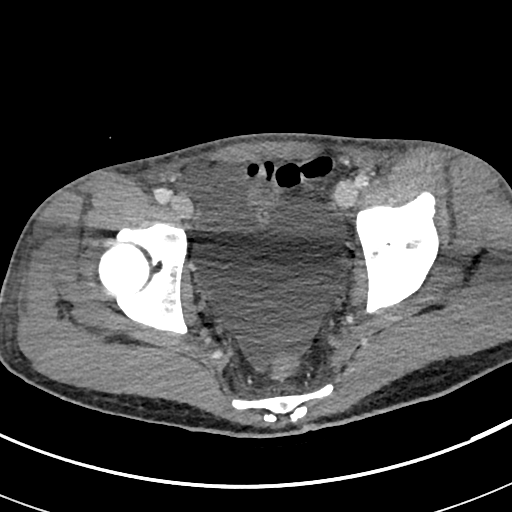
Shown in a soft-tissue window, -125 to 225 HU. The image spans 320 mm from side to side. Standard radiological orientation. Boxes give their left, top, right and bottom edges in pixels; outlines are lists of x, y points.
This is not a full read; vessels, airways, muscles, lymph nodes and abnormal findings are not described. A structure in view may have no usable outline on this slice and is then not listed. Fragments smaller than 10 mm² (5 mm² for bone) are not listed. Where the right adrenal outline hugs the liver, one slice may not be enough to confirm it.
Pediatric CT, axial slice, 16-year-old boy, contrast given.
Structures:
Right femoral head: outline (118, 245) (127, 245) (137, 249) (143, 256) (147, 265) (148, 272) (146, 280) (140, 288) (129, 293) (113, 291) (105, 285) (99, 273) (100, 262) (104, 254) (109, 249)
Small intestine: outline (322, 153) (330, 154) (335, 158) (336, 165) (331, 174) (321, 181) (303, 181) (295, 188) (283, 193) (273, 208) (269, 222) (258, 223) (247, 200) (247, 184) (242, 166) (250, 161) (259, 162) (264, 159) (272, 160) (275, 164) (286, 161) (302, 162)
Rectum: outline (284, 350) (293, 351) (298, 355) (299, 366) (296, 373) (292, 377) (283, 381) (277, 381) (273, 379) (270, 375) (270, 362) (275, 354)
Other bones: outline (156, 223) (180, 228) (186, 237) (186, 252) (180, 277) (180, 303) (186, 327) (184, 333) (158, 329) (133, 320) (118, 305) (116, 299) (117, 293) (129, 294) (139, 289) (141, 291) (163, 266) (161, 260) (154, 264) (150, 253) (141, 245) (133, 242) (128, 245) (119, 244) (118, 233) (124, 228) (144, 229); outline (328, 384) (332, 386) (332, 390) (327, 395) (310, 398) (305, 401) (302, 401) (290, 410) (285, 412) (275, 412) (265, 407) (247, 407) (243, 409) (238, 409) (232, 404) (234, 400) (254, 401) (274, 397) (310, 394) (320, 390); left=264, top=414, right=275, bottom=422; left=290, top=406, right=306, bottom=421; outline (424, 192) (434, 198) (432, 220) (438, 238) (435, 257) (415, 291) (397, 303) (369, 312) (366, 308) (367, 267) (356, 227) (357, 215) (376, 206) (403, 206)
Skin surface: outline (263, 132) (439, 142) (480, 158) (510, 182) (510, 365) (439, 399) (338, 427) (275, 439) (226, 437) (102, 413) (42, 391) (1, 366) (1, 277) (24, 226) (49, 196) (100, 168) (229, 136)